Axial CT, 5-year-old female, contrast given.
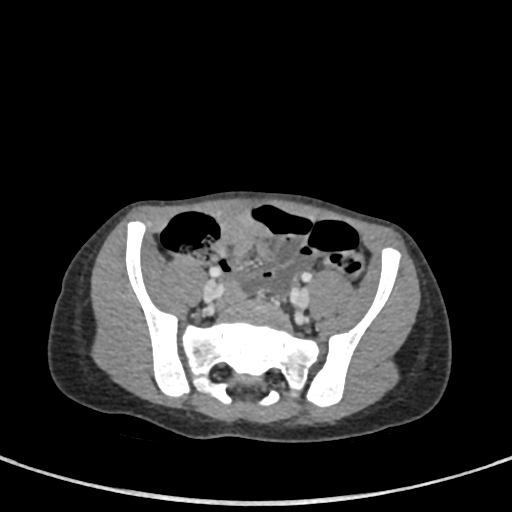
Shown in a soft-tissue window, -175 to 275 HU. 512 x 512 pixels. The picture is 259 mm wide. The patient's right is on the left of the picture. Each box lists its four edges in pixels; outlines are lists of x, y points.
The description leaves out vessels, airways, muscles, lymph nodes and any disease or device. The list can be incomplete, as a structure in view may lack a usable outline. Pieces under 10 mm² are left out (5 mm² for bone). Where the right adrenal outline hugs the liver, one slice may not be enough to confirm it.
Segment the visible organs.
Small intestine at outline (265, 202) (305, 216) (345, 220) (357, 228) (361, 243) (353, 248) (323, 253) (312, 267) (295, 278) (284, 297) (258, 293) (219, 309) (216, 303) (225, 295) (226, 285) (218, 265) (223, 226) (216, 212). Large intestine at outline (192, 209) (212, 213) (217, 217) (221, 226) (222, 239) (219, 252) (215, 261) (210, 265) (170, 255) (158, 242) (159, 232) (174, 214); left=322, top=248, right=366, bottom=278. Bones at outline (131, 222) (140, 222) (145, 228) (139, 251) (139, 264) (146, 292) (160, 311) (171, 314) (177, 320) (177, 354) (188, 386) (188, 390) (180, 395) (165, 393) (160, 388) (154, 374) (152, 341) (148, 325) (126, 268) (128, 225); outline (237, 322) (266, 326) (295, 338) (312, 341) (317, 347) (317, 355) (307, 369) (303, 384) (299, 388) (292, 387) (277, 367) (253, 375) (239, 373) (228, 363) (220, 361) (204, 375) (210, 383) (224, 385) (229, 401) (225, 403) (209, 392) (200, 390) (195, 385) (197, 376) (184, 348) (186, 329) (190, 326) (209, 328); left=262, top=392, right=278, bottom=405; outline (386, 248) (392, 248) (399, 253) (397, 272) (391, 291) (381, 309) (363, 332) (351, 355) (340, 399) (330, 405) (317, 405) (307, 395) (314, 378) (326, 361) (329, 341) (333, 336) (348, 332) (355, 327) (372, 305) (380, 280) (382, 252). Skin surface: outline (223, 191) (309, 196) (386, 220) (412, 238) (435, 276) (451, 334) (451, 367) (447, 385) (427, 413) (403, 425) (329, 442) (277, 443) (234, 437) (200, 439) (178, 435) (132, 417) (91, 409) (60, 390) (48, 366) (48, 334) (62, 280) (83, 244) (111, 216) (131, 204) (148, 200) (186, 200).